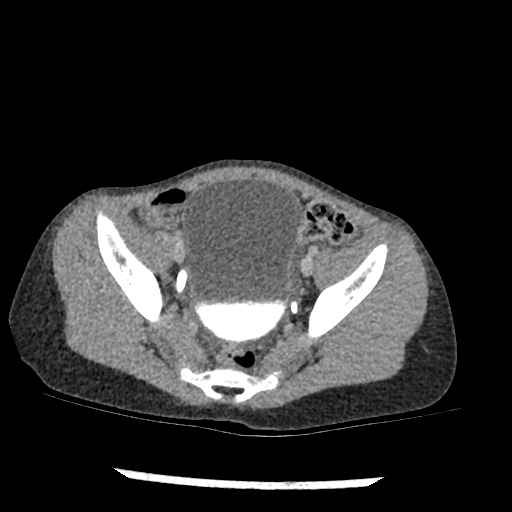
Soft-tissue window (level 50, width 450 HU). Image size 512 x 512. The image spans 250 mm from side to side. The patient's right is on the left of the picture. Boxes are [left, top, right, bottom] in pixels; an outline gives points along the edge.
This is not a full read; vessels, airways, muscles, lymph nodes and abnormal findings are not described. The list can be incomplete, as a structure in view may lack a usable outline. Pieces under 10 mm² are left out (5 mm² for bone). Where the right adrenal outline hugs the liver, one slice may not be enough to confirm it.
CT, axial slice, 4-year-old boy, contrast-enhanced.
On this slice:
[{"structure": "small intestine", "location": ["[137, 187, 187, 231]"]},
{"structure": "large intestine", "location": ["[297, 199, 358, 245]"]},
{"structure": "urinary bladder", "location": ["outline 248,178 273,180 296,194 303,207 303,218 296,229 294,242 305,248 306,253 299,262 301,286 297,292 298,299 291,302 276,327 259,339 232,342 208,332 192,314 182,215 190,195 203,184 221,179"]},
{"structure": "rectum", "location": ["[217, 340, 255, 371]"]},
{"structure": "skeleton", "location": ["outline 100,212 113,223 130,252 153,274 162,300 157,321 150,321 134,307 104,263 97,237 97,219", "outline 183,368 188,368 193,373 197,374 216,369 231,369 242,372 259,381 265,379 274,372 278,372 276,375 277,383 275,387 259,391 243,401 236,401 235,399 237,395 244,391 242,387 214,384 211,388 221,396 219,398 213,398 207,396 198,386 182,379 180,372", "outline 380,244 384,244 387,249 386,257 382,273 370,292 332,328 317,337 310,337 308,335 309,318 319,295 326,288 354,272 371,251"]},
{"structure": "outer skin contour", "location": ["outline 228,159 264,160 290,166 393,214 413,230 439,273 454,325 455,369 449,386 438,400 405,413 308,429 265,431 223,422 159,417 85,401 52,389 31,369 16,343 10,313 28,260 53,218 71,201 91,190 161,183 194,167"]}]